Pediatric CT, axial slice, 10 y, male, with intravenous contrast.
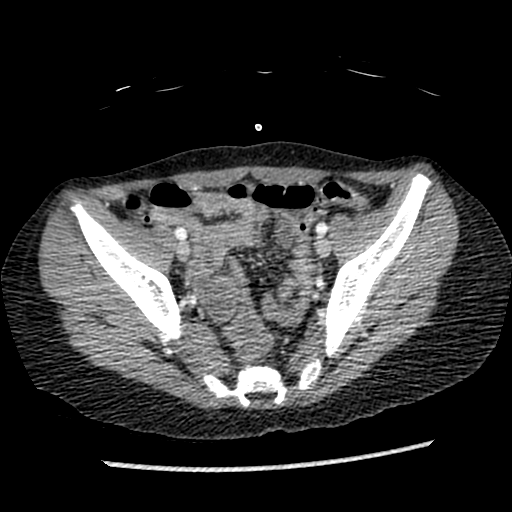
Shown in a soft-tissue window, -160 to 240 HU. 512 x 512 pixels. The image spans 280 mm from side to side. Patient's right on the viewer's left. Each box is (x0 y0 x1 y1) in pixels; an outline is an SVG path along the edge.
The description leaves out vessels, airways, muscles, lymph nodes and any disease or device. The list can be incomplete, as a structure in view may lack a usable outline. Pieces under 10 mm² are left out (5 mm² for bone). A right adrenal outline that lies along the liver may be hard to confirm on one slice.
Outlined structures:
| Structure | Location |
|---|---|
| Large intestine | (121 191 147 222); outline M232 254L239 259L245 271L251 298L255 308V312L253 314L240 313L238 311L236 291L226 266V258L228 255Z; outline M332 179L361 191L372 201V205L364 212L335 211L314 225L311 247L317 273L310 314L301 328L290 332L279 331L264 320L258 297L265 290L271 289L284 303L289 304L293 300L295 278L291 257L299 227L317 199L321 184Z; 19.2 cm² |
| Small intestine | outline M242 180L274 184L310 182L317 187V194L286 250L276 243V222L269 219L262 225L258 246L237 248L224 256L223 266L234 297V313L225 323L217 324L209 318L185 281V270L193 251L190 232L184 226L157 221L150 209L147 191L151 185L166 181L187 190H219Z; (282 281 289 294); 33.9 cm² |
| Rectum | (225 315 273 363); 5.4 cm² |
| Bones | outline M78 204L131 256L167 278L178 306L180 317L178 335L163 332L156 327L107 273L88 244L78 217L72 209Z; outline M249 367H268L275 370L279 374V381L281 385L285 389L283 396L284 398L278 403L275 401L278 395V391L276 389L273 390L268 388L266 390H248L243 394V396L249 402L247 405H244L236 394H230L222 397L217 396L214 391L210 390L204 380L206 375H211L229 391L233 392L238 387V376L240 372Z; outline M316 361H318L320 365L316 377L308 384L306 388L301 389L299 387V382L304 369L309 364L314 363Z; outline M418 174L430 183L410 233L392 262L375 279L376 282L360 311L335 351L328 354L326 313L338 272L346 262L358 256L382 235L405 199L412 179Z |
| Skin surface | outline M268 141L309 144L373 159L422 156L442 167L486 208L510 243L511 272L510 299L493 348L482 365L466 379L435 397L344 427L272 433L251 440L219 443L177 441L95 421L39 387L16 344L1 298L0 270L1 261L16 235L45 197L58 185L74 178L112 174L197 148Z |